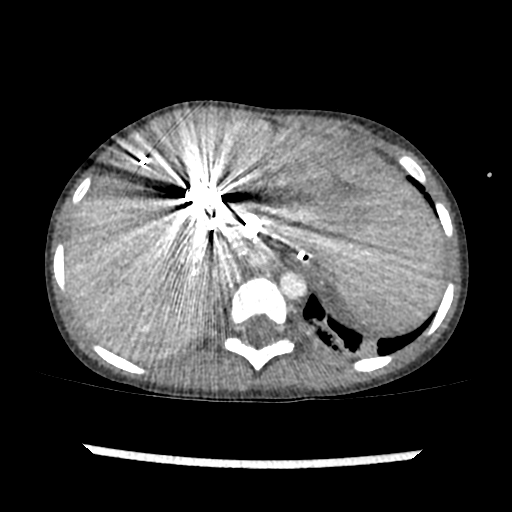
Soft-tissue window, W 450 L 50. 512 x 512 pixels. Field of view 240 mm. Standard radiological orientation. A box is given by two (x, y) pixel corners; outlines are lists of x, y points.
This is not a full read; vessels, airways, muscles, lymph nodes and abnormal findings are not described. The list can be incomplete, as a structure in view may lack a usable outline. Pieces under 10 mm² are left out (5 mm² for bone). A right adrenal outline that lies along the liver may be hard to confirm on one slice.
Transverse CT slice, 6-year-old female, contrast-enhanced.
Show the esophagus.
Outline (295, 245) (308, 246) (314, 251) (315, 254) (314, 262) (307, 269) (301, 272) (293, 271) (287, 266) (285, 262) (286, 253) (291, 247).
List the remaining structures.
Vertebral canal: outline (254, 314) (264, 314) (268, 316) (275, 324) (275, 336) (273, 340) (267, 345) (255, 346) (248, 343) (243, 338) (243, 323) (249, 316)
Liver: outline (214, 118) (269, 120) (276, 128) (284, 124) (347, 139) (367, 146) (397, 169) (424, 199) (443, 238) (444, 285) (431, 311) (413, 325) (394, 332) (374, 331) (360, 324) (333, 295) (316, 249) (298, 242) (285, 247) (268, 264) (232, 280) (218, 296) (197, 335) (174, 355) (158, 362) (142, 362) (98, 342) (76, 314) (67, 285) (66, 243) (80, 204) (107, 166) (128, 146) (171, 126)
Bone: (54, 246)-(64, 286); (73, 180)-(89, 201); outline (98, 346) (124, 358) (138, 367) (141, 371) (139, 373) (133, 373) (109, 363) (101, 357) (96, 351) (96, 347); outline (230, 338) (235, 338) (242, 343) (257, 350) (281, 340) (289, 341) (293, 347) (290, 351) (275, 355) (262, 366) (256, 368) (242, 355) (229, 350) (225, 346) (226, 341); outline (255, 278) (264, 278) (270, 281) (284, 294) (285, 318) (282, 322) (278, 323) (264, 313) (254, 314) (240, 322) (236, 322) (233, 319) (232, 301) (234, 295) (243, 284); (355, 356)-(389, 371); (401, 157)-(424, 180); (431, 286)-(453, 330); (437, 205)-(451, 234)
Body surface (skin): outline (200, 100) (268, 108) (331, 110) (360, 116) (399, 134) (425, 157) (455, 201) (467, 247) (467, 289) (463, 308) (451, 334) (429, 360) (391, 382) (364, 391) (301, 401) (237, 402) (155, 395) (103, 377) (75, 355) (56, 324) (46, 287) (45, 248) (56, 203) (77, 169) (114, 134) (167, 106)